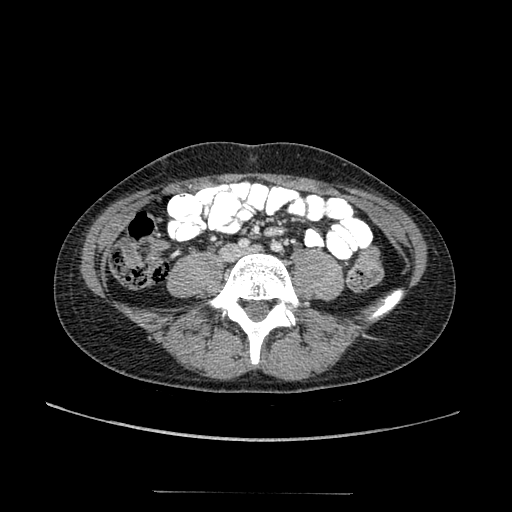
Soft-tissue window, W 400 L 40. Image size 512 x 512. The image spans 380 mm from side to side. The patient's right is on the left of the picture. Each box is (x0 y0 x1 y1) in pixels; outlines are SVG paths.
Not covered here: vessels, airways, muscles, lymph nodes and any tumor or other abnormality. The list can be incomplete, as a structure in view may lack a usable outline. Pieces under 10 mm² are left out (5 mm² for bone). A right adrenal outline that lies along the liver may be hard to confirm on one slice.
Pediatric CT, axial slice, 15 y, male, with intravenous and oral contrast.
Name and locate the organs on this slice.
- Small intestine: outline M235 182L281 187L298 194L343 198L373 233L372 241L342 259L321 246L302 242L308 228L314 227L324 233L332 223L331 219L299 217L279 210L273 215L250 219L235 234L205 232L174 245L164 255L148 251L152 237L167 236L164 229L168 218L166 202L172 195Z; (261 226 285 238)
- Large intestine: outline M142 207L148 209L158 222L156 231L147 240L145 253L152 257L167 258L171 272L166 279L159 283L138 291H131L121 285L111 273L108 267V255L111 246L122 237L134 212Z; (346 244 384 292)
- Bones: outline M255 253L273 256L284 265L297 303L294 305L290 301L284 302L285 307L293 314L295 323L273 327L264 336L258 362L253 364L248 335L228 316L226 310L224 313L222 307H214L210 302L223 289L237 262L244 256Z with a hole M239 297L256 300L277 297L282 301L263 320L254 322L236 303Z; outline M397 291L401 293L398 300L389 309L375 316L374 313L385 303L384 301Z
- Skin surface: outline M205 142H289L319 148L365 170L421 210L445 243L455 280L451 312L436 340L418 357L384 375L358 383L295 393H212L165 387L126 377L84 352L64 329L54 300L56 263L67 235L78 219L122 180L161 156Z